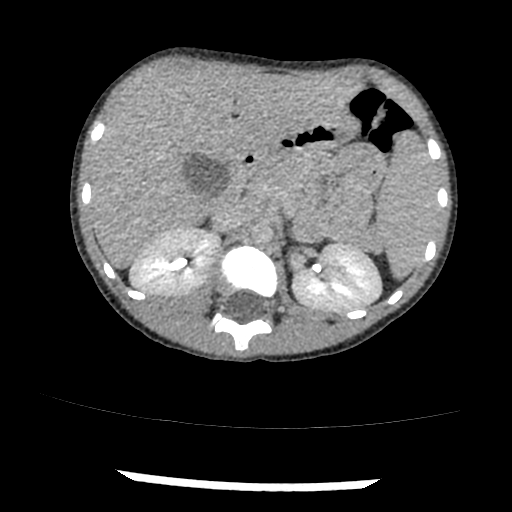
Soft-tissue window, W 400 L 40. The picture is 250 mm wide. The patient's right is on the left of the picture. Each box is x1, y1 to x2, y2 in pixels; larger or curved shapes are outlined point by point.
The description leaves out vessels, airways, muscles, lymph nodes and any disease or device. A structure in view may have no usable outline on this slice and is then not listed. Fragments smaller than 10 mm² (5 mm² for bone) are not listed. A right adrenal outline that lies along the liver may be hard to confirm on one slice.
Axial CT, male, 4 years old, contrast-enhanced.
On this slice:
- Vertebral canal: outline [240, 290, 249, 290, 253, 292, 259, 297, 261, 302, 261, 311, 259, 315, 255, 319, 244, 324, 234, 320, 231, 317, 228, 309, 228, 298, 232, 294]
- Liver: outline [178, 69, 293, 78, 335, 76, 358, 81, 362, 86, 347, 102, 343, 112, 284, 131, 261, 146, 245, 150, 229, 163, 201, 151, 188, 152, 181, 160, 180, 172, 190, 192, 207, 203, 204, 221, 197, 226, 170, 227, 153, 234, 141, 244, 128, 266, 118, 268, 101, 248, 92, 222, 93, 171, 98, 145, 108, 121, 124, 102, 156, 76]
- Gallbladder: outline [192, 153, 204, 154, 224, 163, 227, 166, 230, 180, 226, 188, 218, 194, 206, 199, 197, 196, 192, 191, 186, 182, 182, 169, 184, 159]
- Spleen: outline [410, 131, 420, 138, 433, 166, 436, 213, 431, 238, 419, 261, 409, 273, 396, 278, 386, 253, 377, 211, 396, 138]
- Stomach: outline [335, 117, 350, 117, 359, 123, 359, 130, 350, 141, 340, 145, 296, 153, 264, 166, 257, 164, 256, 155, 273, 140, 298, 128]
- Pancreas: outline [273, 166, 279, 168, 283, 172, 283, 187, 262, 187, 261, 191, 266, 201, 266, 207, 264, 211, 253, 219, 247, 221, 241, 219, 236, 211, 236, 200, 243, 185, 257, 172]; outline [373, 224, 375, 224, 378, 227, 382, 238, 382, 250, 378, 253, 366, 251, 359, 248, 356, 245, 356, 239, 361, 231, 368, 225]
- Duodenum: outline [250, 150, 255, 151, 253, 160, 258, 169, 241, 184, 234, 198, 234, 205, 232, 207, 210, 215, 210, 201, 223, 193, 232, 182, 230, 164, 242, 154]
- Small bowel: outline [357, 142, 364, 142, 380, 152, 386, 159, 386, 165, 372, 199, 369, 219, 356, 235, 354, 243, 336, 242, 327, 237, 314, 243, 302, 243, 283, 216, 266, 215, 268, 202, 263, 188, 281, 190, 285, 186, 285, 171, 279, 162, 300, 154]
- Large bowel: outline [367, 87, 377, 88, 396, 101, 416, 124, 414, 130, 405, 130, 397, 133, 393, 139, 393, 146, 388, 152, 381, 151, 360, 137, 361, 123, 356, 117, 353, 115, 341, 115, 347, 110, 349, 102]
- Right kidney: outline [177, 228, 207, 230, 217, 234, 221, 240, 204, 283, 195, 292, 180, 296, 158, 296, 139, 291, 129, 281, 130, 268, 139, 250, 156, 234]
- Left kidney: outline [330, 244, 354, 246, 375, 264, 382, 285, 381, 294, 375, 301, 349, 311, 331, 312, 307, 307, 296, 299, 292, 289, 289, 255, 293, 252, 303, 254, 306, 257, 304, 266, 307, 270, 316, 262, 320, 251]
- Bone: x1=81 y1=183 x2=90 y2=203; x1=91 y1=123 x2=104 y2=140; x1=104 y1=263 x2=114 y2=277; x1=128 y1=290 x2=144 y2=299; outline [218, 313, 222, 317, 232, 320, 240, 325, 244, 325, 260, 319, 266, 322, 271, 328, 271, 330, 268, 333, 257, 333, 253, 335, 247, 342, 246, 348, 241, 350, 236, 349, 234, 338, 230, 333, 223, 331, 217, 332, 215, 330, 213, 320, 216, 314]; outline [242, 246, 250, 246, 259, 250, 265, 254, 273, 264, 275, 268, 276, 284, 271, 295, 262, 295, 246, 287, 236, 287, 228, 281, 222, 270, 222, 261, 231, 250]; x1=347 y1=309 x2=365 y2=318; x1=388 y1=290 x2=402 y2=304; x1=425 y1=241 x2=435 y2=260; x1=428 y1=139 x2=440 y2=158; x1=437 y1=188 x2=447 y2=206
- Body surface (skin): outline [174, 47, 199, 47, 281, 60, 363, 58, 391, 68, 414, 86, 433, 112, 449, 145, 456, 176, 457, 210, 445, 261, 429, 288, 407, 311, 353, 347, 294, 361, 226, 361, 201, 357, 154, 341, 116, 312, 94, 282, 74, 239, 70, 215, 74, 153, 84, 123, 106, 88, 140, 60]